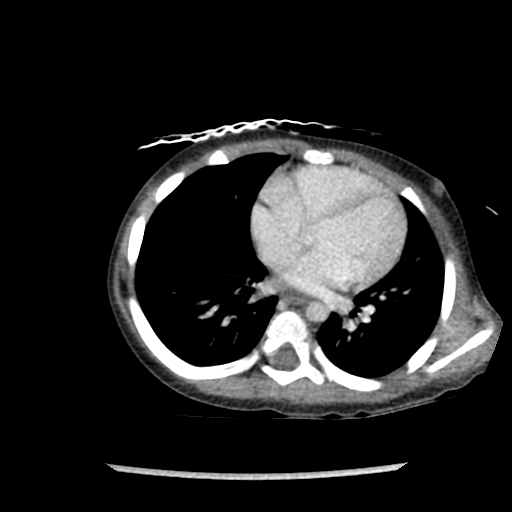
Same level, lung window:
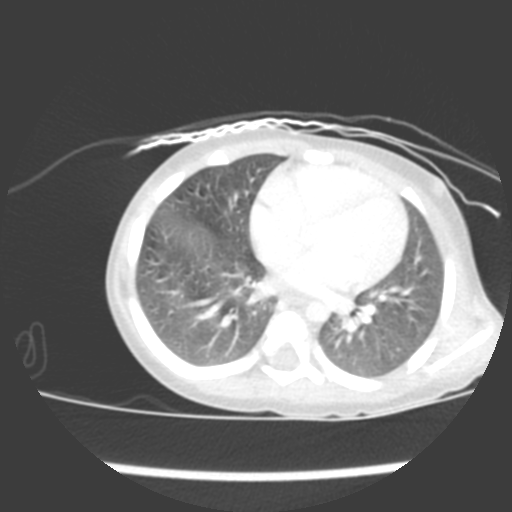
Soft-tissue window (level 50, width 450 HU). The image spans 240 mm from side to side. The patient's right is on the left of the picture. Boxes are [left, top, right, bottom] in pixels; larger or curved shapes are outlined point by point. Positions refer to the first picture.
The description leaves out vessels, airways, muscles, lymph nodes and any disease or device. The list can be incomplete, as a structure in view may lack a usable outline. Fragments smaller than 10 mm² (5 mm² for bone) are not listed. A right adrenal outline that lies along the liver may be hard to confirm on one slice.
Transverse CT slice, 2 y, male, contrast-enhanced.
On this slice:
- Right lung: outline 252,154 276,154 285,160 265,178 249,211 249,240 265,274 257,281 248,275 242,285 230,291 239,296 244,287 248,288 250,293 245,303 249,306 258,302 263,304 273,297 273,312 261,336 244,355 220,363 198,365 175,353 158,336 142,308 136,291 136,266 144,233 156,209 189,176 208,166 224,166 with a hole 207,298 212,300 208,305 190,305 with a hole 218,302 222,304 213,318 195,318 with a hole 228,313 235,313 238,318 226,328 220,328 217,325
- Heart: outline 302,164 336,165 364,172 386,185 404,210 406,231 397,259 383,276 360,291 339,297 300,291 275,276 256,253 250,222 258,196 274,174
- Spinal canal: [274, 347, 297, 369]
- Esophagus: [283, 292, 307, 306]
- Left lung: outline 406,202 424,218 443,263 439,312 429,334 400,365 381,375 352,373 326,354 318,334 334,314 339,320 335,332 344,331 345,341 349,343 359,326 369,324 377,311 370,301 364,305 355,303 361,292 368,291 368,296 378,302 398,302 390,294 398,292 405,296 411,291 411,287 404,289 397,285 387,289 374,287 402,258 409,229
- Bones: [127, 216, 144, 263]; outline 133,301 137,304 151,329 163,345 176,357 191,366 219,366 249,358 255,352 257,353 257,358 246,369 222,378 195,380 181,376 154,355 142,339 130,308 130,303; [154, 173, 183, 201]; [208, 150, 227, 163]; outline 283,312 293,312 303,322 306,332 303,341 308,344 308,361 309,364 323,376 323,381 320,384 315,383 307,376 303,376 282,385 262,369 266,366 274,370 290,372 296,369 301,363 295,347 289,341 285,341 269,353 263,349 268,339 267,331 271,323; [304, 150, 332, 163]; outline 317,347 319,347 322,354 340,370 353,376 373,380 377,382 379,386 368,391 356,390 339,384 333,379 330,379 326,375 323,365 314,353; [401, 187, 423, 210]; [409, 340, 436, 372]; outline 490,328 491,333 480,344 460,354 444,366 433,372 426,370 426,368 438,360 451,354 480,331; [442, 261, 455, 319]
- Skin surface: outline 255,121 274,122 305,132 376,146 418,166 443,185 459,212 477,276 499,321 491,354 472,380 433,401 391,413 301,419 268,412 223,409 198,402 167,386 138,359 117,324 108,295 108,265 121,222 150,177 187,143 213,128